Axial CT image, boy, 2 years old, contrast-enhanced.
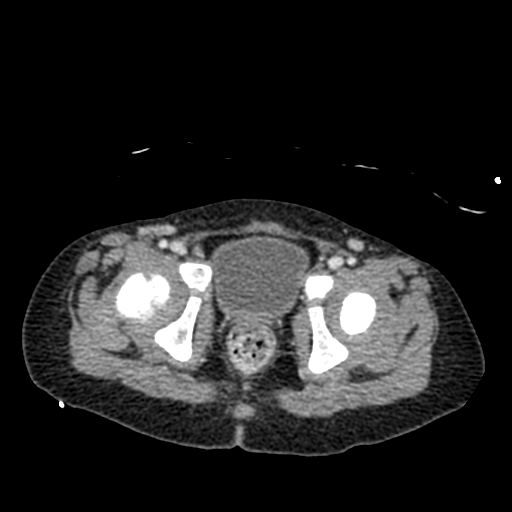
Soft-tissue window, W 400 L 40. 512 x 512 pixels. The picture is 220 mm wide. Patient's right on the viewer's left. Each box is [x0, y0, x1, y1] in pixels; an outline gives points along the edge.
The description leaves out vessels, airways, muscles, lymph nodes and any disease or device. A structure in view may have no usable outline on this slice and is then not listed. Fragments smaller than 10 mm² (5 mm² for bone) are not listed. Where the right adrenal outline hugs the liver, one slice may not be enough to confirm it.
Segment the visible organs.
Upper right femur: [115, 273, 169, 321]
Bladder: outline 260,236 283,240 306,253 307,264 295,299 288,311 278,317 241,318 228,315 216,299 214,252 226,242
Rectum: [224, 320, 277, 376]
Upper left femur: [339, 292, 375, 335]
Remaining bones: outline 192,296 199,298 200,302 191,331 191,355 187,360 181,361 174,358 155,341 155,334 157,331 176,321 182,315 190,297; [179, 263, 211, 291]; [306, 275, 333, 299]; outline 317,306 322,309 323,320 331,336 344,346 348,352 345,359 320,373 314,373 308,367 308,362 313,348 313,330 308,310
Body surface (skin): outline 240,198 280,200 314,208 393,244 439,271 461,300 481,346 481,372 467,398 450,413 403,435 330,455 304,456 202,449 166,442 65,405 37,384 24,358 22,325 38,280 66,246 107,226